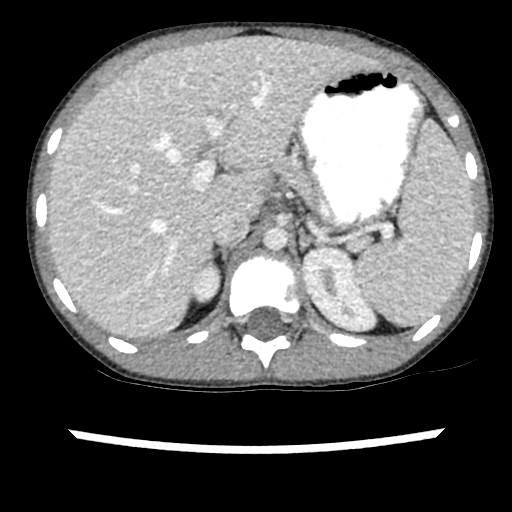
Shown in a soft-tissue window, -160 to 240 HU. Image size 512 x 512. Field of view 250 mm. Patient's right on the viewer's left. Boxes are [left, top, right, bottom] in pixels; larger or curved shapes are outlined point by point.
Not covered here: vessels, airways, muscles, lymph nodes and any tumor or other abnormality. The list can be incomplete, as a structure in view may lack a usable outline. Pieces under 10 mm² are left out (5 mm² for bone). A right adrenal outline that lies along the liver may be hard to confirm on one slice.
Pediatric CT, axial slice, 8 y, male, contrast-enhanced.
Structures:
| Structure | Location |
|---|---|
| Liver | outline 250,36 332,46 374,58 383,66 336,74 318,88 293,128 259,215 251,216 234,207 218,209 211,215 212,244 207,259 194,274 187,307 171,330 149,339 133,339 109,331 91,320 76,303 52,255 49,190 54,161 64,135 99,92 141,60 175,48 |
| Right kidney | [193, 263, 220, 303] |
| Right adrenal gland | [214, 249, 228, 264] |
| Spinal canal | [248, 308, 282, 341] |
| Pancreas | outline 287,156 289,157 289,164 291,166 303,171 306,174 310,182 314,196 314,209 310,208 302,195 279,175 278,168 280,163 282,159; [347, 236, 371, 251] |
| Stomach | outline 384,69 404,76 421,92 425,101 411,160 401,191 388,211 360,227 333,229 318,215 314,186 298,139 298,124 314,96 331,79 355,71 |
| Left kidney | outline 320,247 337,248 349,255 354,282 377,318 372,330 342,329 329,321 311,300 304,284 302,261 310,250 |
| Left adrenal gland | [305, 235, 317, 244] |
| Spleen | outline 427,117 443,131 465,170 473,209 472,239 461,277 444,304 418,324 399,325 386,318 365,297 356,281 354,264 375,244 400,238 397,225 400,206 418,148 420,127 |
| Bones | [36, 195, 46, 225]; [48, 130, 61, 152]; [54, 280, 74, 310]; [110, 338, 135, 353]; [189, 332, 207, 343]; outline 257,257 283,262 291,270 293,282 287,288 285,298 297,301 298,307 295,311 283,311 270,305 261,305 242,315 233,313 230,307 230,294 234,273 242,263; outline 247,335 250,335 262,342 267,342 279,336 283,336 287,340 288,345 284,348 276,350 272,354 269,362 265,365 254,351 250,349 245,349 242,346 242,341 244,337; [331, 334, 363, 347]; [414, 316, 439, 339]; [449, 116, 457, 125]; [466, 154, 477, 177]; [469, 233, 481, 266] |
| Skin surface | outline 259,21 329,24 367,32 409,52 448,88 473,124 489,171 493,231 483,275 469,307 449,334 413,366 384,379 325,387 264,385 204,390 155,385 124,377 101,364 74,340 52,312 36,280 26,229 27,184 34,149 46,122 71,87 96,61 120,44 171,26 |